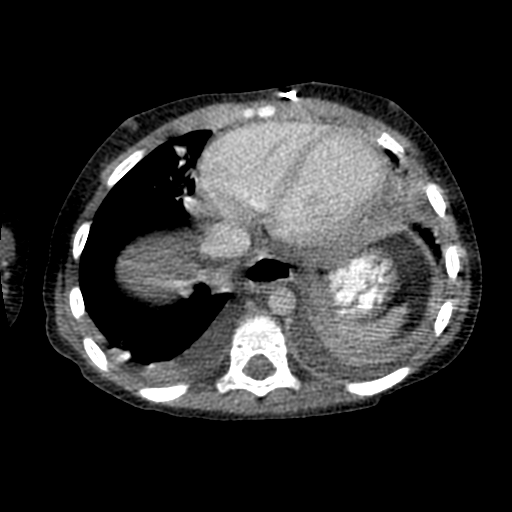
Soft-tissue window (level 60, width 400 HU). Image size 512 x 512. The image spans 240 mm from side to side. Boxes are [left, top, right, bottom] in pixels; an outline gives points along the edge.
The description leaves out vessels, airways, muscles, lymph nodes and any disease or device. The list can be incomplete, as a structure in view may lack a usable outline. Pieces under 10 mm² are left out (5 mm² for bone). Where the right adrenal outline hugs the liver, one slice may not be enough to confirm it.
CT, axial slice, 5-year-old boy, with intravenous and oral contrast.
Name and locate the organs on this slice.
| Organ or tissue | Where |
|---|---|
| Spinal canal | [245, 356, 272, 379] |
| Right lung | outline 167,142 172,144 177,160 175,168 181,174 173,196 180,215 176,219 156,220 122,244 111,261 111,285 119,299 145,317 170,312 203,286 211,297 222,295 225,300 207,326 188,345 170,356 158,355 145,361 132,352 131,345 126,344 126,335 113,343 97,325 84,301 80,264 94,218 104,200 136,165; [177, 132, 206, 151]; 28.0 cm² |
| Heart | outline 264,121 329,123 360,130 373,138 385,154 387,171 383,185 361,216 330,239 300,249 258,252 237,258 217,257 207,247 197,210 195,182 200,156 206,144 218,134; 46.5 cm² |
| Esophagus | [242, 256, 300, 285]; 3.1 cm² |
| Liver | outline 182,226 195,229 203,242 203,263 192,290 169,302 149,301 126,291 116,274 116,265 124,249 142,236; 11.5 cm² |
| Spleen | outline 396,304 402,304 407,308 405,319 398,333 390,341 380,347 370,350 354,349 341,345 332,338 331,333 334,328 367,324 386,314; 4.1 cm² |
| Stomach | outline 372,249 389,253 397,263 397,280 387,303 380,312 364,321 341,322 331,319 320,304 319,291 322,281 340,263; 9.6 cm² |
| Bones | [69, 287, 84, 318]; [73, 224, 88, 257]; [84, 338, 107, 370]; outline 137,151 140,151 142,153 141,157 118,180 109,185 108,179 114,170 125,159; [140, 385, 186, 401]; outline 256,317 267,318 279,328 284,339 287,367 295,379 297,387 276,387 263,395 257,395 243,388 229,388 220,391 218,384 224,381 223,378 230,369 232,361 230,352 234,336 238,329 with a hole 256,353 264,354 277,369 272,376 264,380 252,379 241,371 247,360; [238, 108, 255, 120]; [260, 106, 274, 117]; outline 401,368 407,368 407,373 399,381 378,392 369,395 360,395 348,389 348,386 350,384 370,382 382,378; [377, 133, 403, 153]; [426, 184, 445, 217]; [434, 301, 452, 334]; [445, 246, 459, 278] |
| Skin surface | [1, 219, 30, 306]; outline 306,82 347,86 392,101 423,128 445,159 467,205 481,262 479,308 462,349 435,373 373,405 303,418 212,420 176,416 131,405 93,384 50,341 40,295 40,274 54,223 88,160 120,124 156,106 200,94 243,92 |